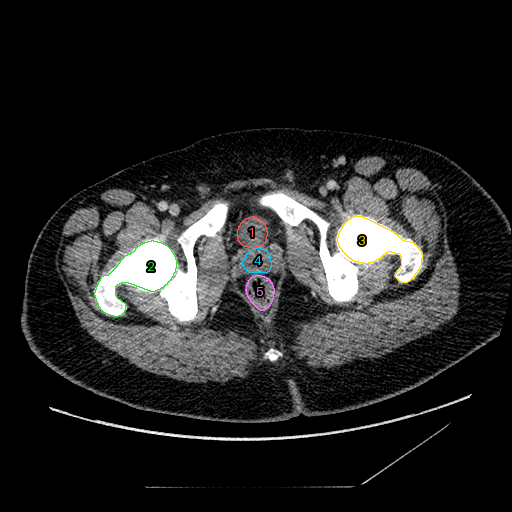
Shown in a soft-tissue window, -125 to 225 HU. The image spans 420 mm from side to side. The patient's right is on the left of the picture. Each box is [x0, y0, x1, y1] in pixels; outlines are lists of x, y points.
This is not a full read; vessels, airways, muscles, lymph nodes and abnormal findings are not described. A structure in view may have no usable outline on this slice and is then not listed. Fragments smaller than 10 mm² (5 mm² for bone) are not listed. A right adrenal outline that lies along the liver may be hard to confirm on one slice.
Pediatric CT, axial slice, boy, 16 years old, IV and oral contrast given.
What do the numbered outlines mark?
1: urinary bladder
2: right proximal femur
3: left femoral head
4: prostate
5: rectum
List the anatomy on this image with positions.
Right proximal femur: outline 151,240 167,245 173,252 176,259 173,276 167,284 155,291 127,282 118,284 115,287 115,294 125,303 124,312 118,316 103,312 94,295 101,276 107,275 125,255 132,252 137,246; 21.7 cm²
Urinary bladder: [237, 216, 267, 247]; 5.2 cm²
Prostate: [242, 248, 271, 272]; 4.1 cm²
Rectum: [245, 275, 274, 310]; 5.3 cm²
Left femoral head: outline 353,216 367,218 393,231 403,240 413,242 419,248 422,254 421,265 409,281 401,282 394,275 401,266 401,257 398,253 389,251 375,261 363,263 352,260 341,250 337,242 338,233 343,224; 20.0 cm²
Other bones: outline 217,204 222,204 225,207 223,224 213,235 199,235 193,244 193,257 196,267 197,312 192,318 181,320 170,312 168,302 159,291 168,284 178,268 182,272 188,269 184,249 178,242 179,238; outline 273,194 283,194 291,198 325,222 327,227 323,236 328,252 334,255 340,250 356,264 357,289 349,299 339,301 330,294 324,266 320,258 320,244 323,236 318,225 308,217 295,225 286,222 263,200 266,196; [268, 354, 275, 359]
Skin surface: outline 252,128 335,130 402,140 439,152 463,168 495,200 510,223 510,290 496,336 430,380 384,401 331,415 249,425 140,411 86,391 48,368 30,349 22,332 20,317 28,259 49,218 81,190 133,164 208,136